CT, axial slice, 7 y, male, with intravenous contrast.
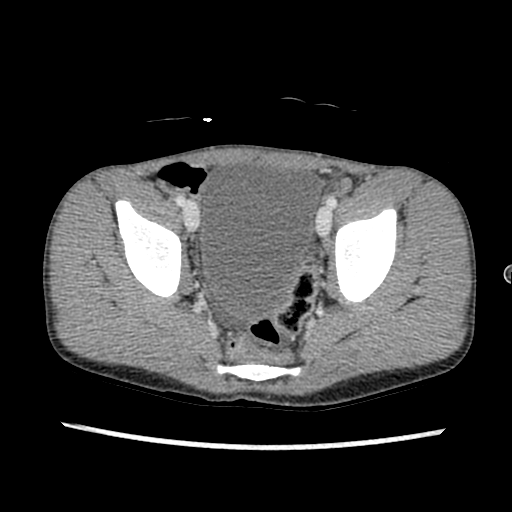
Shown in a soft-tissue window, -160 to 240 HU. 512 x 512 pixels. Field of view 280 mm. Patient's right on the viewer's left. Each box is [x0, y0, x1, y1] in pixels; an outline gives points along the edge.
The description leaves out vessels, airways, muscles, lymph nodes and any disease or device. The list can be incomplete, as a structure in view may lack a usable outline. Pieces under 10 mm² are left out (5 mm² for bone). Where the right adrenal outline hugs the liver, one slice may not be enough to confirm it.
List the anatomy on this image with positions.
- Small intestine: [155, 160, 207, 199]; [328, 174, 351, 195]; 5.8 cm²
- Large intestine: outline 310,260 312,260 315,265 317,277 317,294 315,303 297,335 291,338 285,335 278,328 274,317 288,303 302,271; 5.2 cm²
- Urinary bladder: outline 225,165 313,172 322,179 307,252 289,298 281,309 265,317 250,319 230,313 214,297 204,273 201,253 203,190 208,174; 44.5 cm²
- Rectum: [226, 319, 295, 365]; 6.9 cm²
- Bones: outline 120,200 129,202 136,213 177,236 181,248 180,274 176,290 172,294 168,296 155,294 132,272 119,232 116,202; outline 247,364 259,364 270,367 273,366 285,368 287,370 299,368 299,372 296,375 289,372 283,373 275,377 269,377 262,380 254,380 241,377 228,371 222,373 218,372 218,366 231,367; outline 385,209 392,209 396,214 392,263 381,283 367,297 356,302 350,301 340,291 338,283 335,264 336,235 345,225 370,219
- Skin surface: outline 224,144 308,150 372,164 406,166 446,186 465,212 475,251 474,330 469,348 460,362 435,377 355,401 318,407 281,407 252,402 208,401 154,391 90,373 64,360 52,345 46,327 43,255 50,221 65,193 80,178 98,168 170,159 199,148